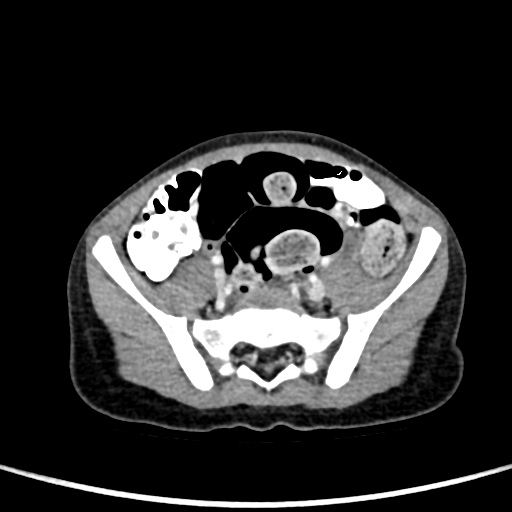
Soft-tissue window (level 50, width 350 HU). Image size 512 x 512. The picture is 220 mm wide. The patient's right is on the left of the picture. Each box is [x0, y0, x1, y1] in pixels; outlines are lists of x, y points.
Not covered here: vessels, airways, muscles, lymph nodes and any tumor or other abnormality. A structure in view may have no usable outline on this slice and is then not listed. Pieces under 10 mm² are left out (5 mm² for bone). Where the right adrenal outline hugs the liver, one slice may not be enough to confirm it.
Transverse CT slice, 3-year-old female, contrast given.
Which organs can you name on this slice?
Large bowel and small bowel.
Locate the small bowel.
Outline 304,158 357,167 365,172 383,192 385,199 382,203 374,207 362,208 357,213 359,236 355,249 355,262 339,255 346,243 343,224 326,209 312,207 304,201 312,187.
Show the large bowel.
Outline 257,150 283,152 303,162 311,184 303,202 311,208 330,213 342,225 344,244 339,252 321,257 312,273 300,283 289,283 279,290 250,298 240,298 233,291 226,278 220,250 215,243 207,243 201,236 199,248 162,280 152,279 134,266 127,250 128,233 153,192 166,179 183,168 191,167 199,170 200,181 206,165; outline 385,202 391,204 400,213 407,229 409,244 400,262 387,276 373,279 365,275 357,264 357,248 361,235 359,213 364,209 376,208.
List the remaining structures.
Bone: outline 103,237 110,240 141,295 157,309 182,318 189,329 199,320 216,320 255,308 283,309 313,318 335,319 340,334 311,356 315,365 311,371 304,368 308,354 293,341 264,347 240,341 230,348 224,360 212,355 196,340 195,348 211,378 208,388 199,388 184,371 160,325 96,258 94,247; [222, 363, 230, 373]; [238, 366, 299, 386]; outline 426,228 433,229 439,236 439,242 431,259 419,276 382,312 348,379 337,387 329,385 327,382 328,370 342,343 349,317 373,309 393,292 404,276 414,256 421,234
Body surface (skin): outline 276,130 311,132 354,148 428,198 447,219 465,260 465,301 459,336 463,371 457,388 442,405 424,415 385,425 335,431 225,429 188,433 120,421 93,409 78,394 68,367 66,284 70,262 84,230 111,200 177,154 226,134